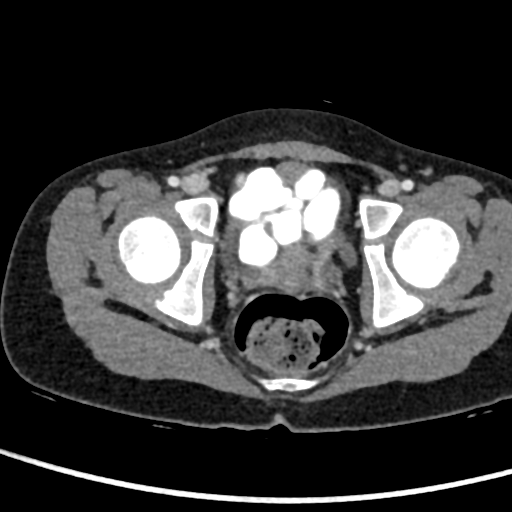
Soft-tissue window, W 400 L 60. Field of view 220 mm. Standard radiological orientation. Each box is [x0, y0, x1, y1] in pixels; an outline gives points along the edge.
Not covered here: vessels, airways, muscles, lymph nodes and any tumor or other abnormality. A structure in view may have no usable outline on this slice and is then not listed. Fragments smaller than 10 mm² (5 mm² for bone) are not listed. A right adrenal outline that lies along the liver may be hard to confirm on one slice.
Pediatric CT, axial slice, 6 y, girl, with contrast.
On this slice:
[{"structure": "right femoral head", "location": ["outline 143,217 156,217 163,220 171,227 177,238 179,246 177,265 170,275 159,281 145,282 136,279 128,272 121,256 119,240 122,231 129,223"]},
{"structure": "gonads (ovaries)", "location": ["[226, 223, 234, 243]", "[340, 243, 355, 266]"]},
{"structure": "small intestine", "location": ["outline 264,166 274,169 285,184 292,186 309,169 322,170 327,185 338,191 341,207 333,230 325,238 313,243 310,236 302,231 294,243 281,245 266,266 256,267 238,257 239,234 247,223 230,215 228,203 237,188 235,176"]},
{"structure": "rectum", "location": ["outline 260,291 287,292 296,296 323,294 336,299 346,308 351,320 346,346 327,364 300,375 275,375 256,367 235,349 232,327 244,302"]},
{"structure": "uterus and cervix", "location": ["[243, 276, 276, 288]"]},
{"structure": "urinary bladder", "location": ["outline 293,247 303,248 311,256 311,261 303,272 298,275 290,277 271,276 264,273 264,271 272,265 285,250", "[277, 162, 306, 178]"]},
{"structure": "left femoral head", "location": ["outline 421,219 434,219 447,225 453,231 458,245 455,262 440,280 431,286 421,286 404,278 396,268 393,258 394,248 400,234 411,223"]},
{"structure": "other bones", "location": ["outline 194,240 213,246 203,273 201,285 202,315 201,321 196,325 186,323 164,313 156,306 156,301 161,301 164,298 164,292 173,287 190,261 191,244", "outline 201,197 211,197 216,201 217,204 217,215 213,227 213,234 211,236 206,235 196,228 191,230 175,208 176,203 179,201", "[262, 378, 315, 391]", "outline 363,199 389,202 397,204 401,207 401,212 386,233 372,239 365,237 364,226 361,221 359,211 360,202", "outline 380,244 384,248 385,263 397,283 407,294 419,299 423,306 412,315 388,325 377,327 374,325 373,320 374,288 364,247"]},
{"structure": "skin surface", "location": ["outline 261,108 333,112 411,146 510,175 510,401 476,413 361,431 301,433 283,429 208,429 158,425 71,401 38,389 17,373 1,354 1,270 27,210 42,190 63,173 91,160 170,140 228,116"]}]